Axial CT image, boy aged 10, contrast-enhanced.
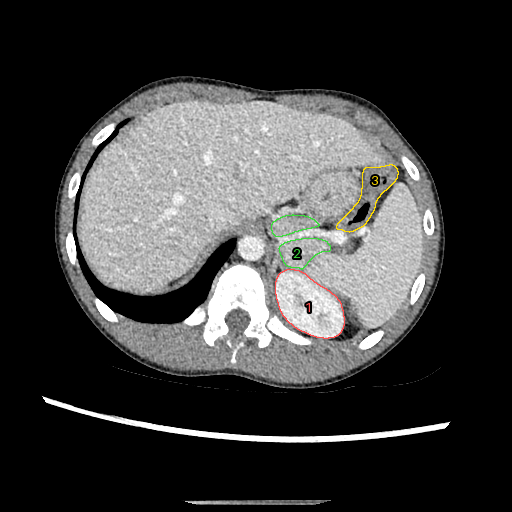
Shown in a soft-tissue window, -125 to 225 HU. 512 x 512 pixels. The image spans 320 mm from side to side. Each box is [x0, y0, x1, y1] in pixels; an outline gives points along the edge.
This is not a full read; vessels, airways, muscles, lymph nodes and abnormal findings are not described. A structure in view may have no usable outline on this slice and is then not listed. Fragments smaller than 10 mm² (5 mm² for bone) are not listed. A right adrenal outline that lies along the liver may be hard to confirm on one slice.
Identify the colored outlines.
1: left kidney
2: pancreas
3: large intestine
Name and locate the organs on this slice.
| Label | Position |
|---|---|
| Spinal canal | [225, 308, 249, 331] |
| Right lung | outline 230,241 234,242 233,248 215,272 205,298 186,317 170,323 139,321 115,311 94,292 84,274 80,259 82,258 93,277 105,288 141,298 157,298 189,284 210,257 |
| Liver | outline 256,100 341,118 349,122 385,162 319,170 303,189 262,216 213,237 197,253 187,270 155,290 135,293 105,283 88,262 79,234 86,183 105,150 139,117 160,106 183,101 231,104 |
| Spleen | outline 398,182 406,185 417,210 422,235 420,264 398,309 380,325 368,328 353,317 348,304 337,291 316,281 306,268 321,254 349,255 357,251 368,237 384,200 |
| Stomach | [303, 170, 359, 222] |
| Pancreas | [271, 214, 319, 236]; [278, 238, 330, 269] |
| Large intestine | outline 389,164 392,164 397,168 397,178 377,199 374,210 366,223 349,232 337,229 337,223 353,207 360,197 363,169 365,167 379,167 |
| Right adrenal gland | [197, 241, 214, 264] |
| Left adrenal gland | [272, 254, 283, 274] |
| Left kidney | outline 286,269 305,273 337,297 344,316 344,325 338,335 328,338 310,335 294,327 282,315 276,299 275,281 278,274 |
| Bones | [66, 233, 75, 263]; [68, 173, 79, 197]; [92, 124, 113, 144]; outline 96,299 105,304 115,314 117,318 116,321 110,321 106,319 99,312 95,304; [185, 309, 204, 325]; outline 236,265 253,269 262,281 265,306 269,313 264,326 271,335 268,344 264,347 258,345 259,340 256,337 247,336 244,333 251,318 249,313 239,306 232,308 224,316 228,328 226,334 216,338 213,345 206,343 203,337 209,317 208,304 214,294 216,284 226,270; [231, 351, 235, 362]; outline 274,316 290,331 300,335 310,342 308,344 296,344 274,333 268,327 268,322; outline 377,331 383,332 380,339 371,347 362,349 359,346 361,341 370,334; [402, 157, 419, 180]; outline 421,274 423,274 425,278 423,288 417,299 413,303 411,303 411,288 417,277; [423, 210, 434, 234] |
| Skin surface | outline 176,76 211,78 262,90 318,88 346,92 376,106 420,157 431,175 441,207 444,232 441,270 431,298 417,321 372,364 337,383 309,389 288,389 231,375 178,377 151,369 130,357 83,310 66,279 56,249 54,220 62,177 82,138 106,113 146,84 |